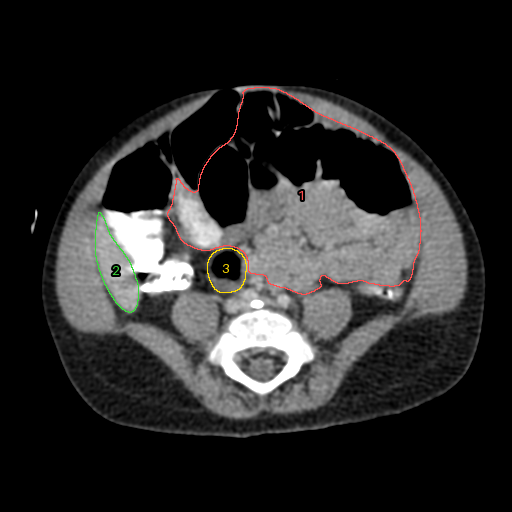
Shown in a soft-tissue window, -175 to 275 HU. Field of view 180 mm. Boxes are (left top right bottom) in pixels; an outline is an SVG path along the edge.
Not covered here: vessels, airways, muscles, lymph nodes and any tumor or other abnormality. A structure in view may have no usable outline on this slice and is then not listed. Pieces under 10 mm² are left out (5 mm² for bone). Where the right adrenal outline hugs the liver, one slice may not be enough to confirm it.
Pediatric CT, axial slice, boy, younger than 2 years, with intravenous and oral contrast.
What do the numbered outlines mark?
1: small intestine
2: liver
3: duodenum
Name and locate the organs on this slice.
[{"structure": "liver", "location": ["outline M98 212L103 216L109 233L129 260L137 280L138 300L135 309L131 312L125 311L115 302L104 284L98 268L95 256V229Z"]},
{"structure": "duodenum", "location": ["(207 248 246 292)"]},
{"structure": "small intestine", "location": ["outline M254 87L286 92L316 112L380 140L395 152L413 189L420 217L419 250L408 281L394 286L362 280L337 283L322 275L319 288L301 294L268 283L262 274L250 273L245 254L236 247L224 245L201 250L180 239L167 216L175 179L178 178L193 192L198 189L204 165L235 131L242 92Z"]},
{"structure": "large intestine", "location": ["outline M228 88L237 90L241 96L233 130L205 159L194 190L174 175L171 198L162 220L164 254L186 252L192 265L193 283L184 289L149 295L142 289L133 261L116 239L101 208L108 170L118 157L174 126L210 94Z", "(356 284 402 301)"]},
{"structure": "bones", "location": ["outline M257 310H267L286 318L291 324V329L301 336L313 355L311 359L301 364L294 375L265 393L254 391L230 377L218 361L210 358L212 350L222 335L229 331L232 321L247 312Z with a hole M250 346H273L282 349L288 355V362L269 382H257L245 375L232 359L237 351Z"]},
{"structure": "skin surface", "location": ["outline M234 84L309 86L345 96L380 114L408 135L446 177L473 225L485 270L483 319L477 348L464 375L446 392L407 411L364 421L287 433L227 437L152 431L115 423L94 411L73 387L46 322L41 295L48 240L70 187L87 162L140 115L185 94Z"]}]